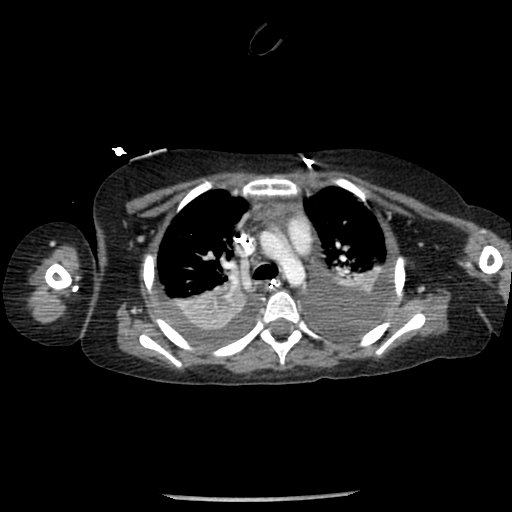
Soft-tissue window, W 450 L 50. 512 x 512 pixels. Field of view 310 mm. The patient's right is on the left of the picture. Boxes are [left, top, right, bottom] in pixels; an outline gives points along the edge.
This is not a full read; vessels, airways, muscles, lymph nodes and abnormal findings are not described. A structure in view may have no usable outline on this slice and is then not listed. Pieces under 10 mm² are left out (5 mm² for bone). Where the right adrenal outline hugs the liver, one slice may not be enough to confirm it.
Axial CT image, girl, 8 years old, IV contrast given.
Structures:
| Label | Position |
|---|---|
| Right lung | outline 211,190 224,190 231,197 241,198 246,203 246,209 233,225 229,236 222,239 225,248 217,259 220,266 217,271 225,278 198,293 172,296 166,291 158,270 160,245 168,227 181,210 with a hole 209,249 216,259 205,261 201,256; area 22.0 cm² |
| Esophagus | [265, 277, 281, 290] |
| Vertebral canal | [271, 318, 290, 336] |
| Left lung | outline 330,186 341,188 353,195 374,215 379,224 383,234 385,256 367,269 352,268 346,256 347,245 337,241 334,245 340,252 336,255 329,252 323,246 306,212 305,200; area 15.6 cm² |
| Bone | [45, 263, 71, 289]; outline 143,334 164,349 181,365 177,366 158,351 144,347 139,341 140,336; [143, 256, 154, 289]; outline 159,319 163,320 176,331 185,340 190,349 185,349 174,343 162,331 157,322 157,320; outline 206,182 210,184 209,188 195,196 178,209 181,201 193,189; outline 259,321 263,326 262,328 239,351 230,355 223,356 218,356 214,353 220,348 242,338 249,333; [243, 178, 296, 195]; outline 266,329 274,340 278,343 286,342 295,330 297,330 301,334 299,339 286,352 283,363 280,362 280,357 278,353 269,343 262,338 261,333; [264, 292, 298, 322]; outline 301,322 312,333 317,336 315,337 303,330 299,325; [336, 179, 364, 199]; outline 384,323 388,323 388,326 375,341 368,345 361,344 363,337 368,332; outline 417,313 422,314 425,318 423,324 420,327 404,332 395,338 381,353 376,353 377,350; [394, 258, 404, 295]; [479, 246, 502, 273] |
| Body surface (skin) | outline 179,148 242,153 307,153 358,148 397,156 429,170 468,202 497,214 510,224 510,298 497,331 481,350 466,357 437,359 381,375 279,385 187,385 153,381 106,369 74,345 46,345 22,334 10,320 1,297 1,278 20,242 36,228 52,222 70,224 88,232 92,227 96,194 117,168 127,160 153,150 |